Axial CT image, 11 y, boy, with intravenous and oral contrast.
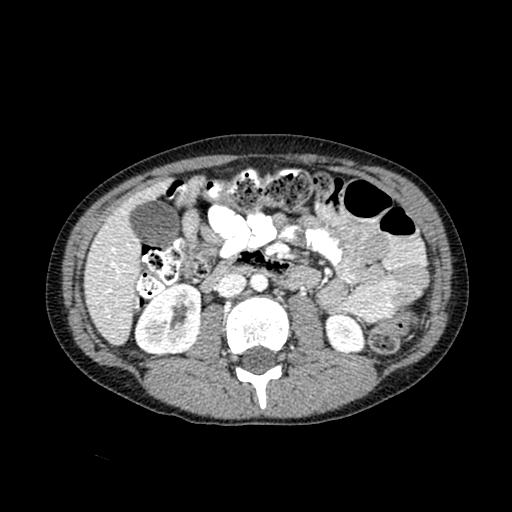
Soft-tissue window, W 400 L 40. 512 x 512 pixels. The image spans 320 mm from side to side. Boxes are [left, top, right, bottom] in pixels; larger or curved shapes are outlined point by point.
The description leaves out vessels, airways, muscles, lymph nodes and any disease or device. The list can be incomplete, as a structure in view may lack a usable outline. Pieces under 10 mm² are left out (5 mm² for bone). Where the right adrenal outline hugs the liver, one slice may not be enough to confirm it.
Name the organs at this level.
Spinal canal, liver, gallbladder, duodenum, small intestine, large intestine, right kidney and left kidney.
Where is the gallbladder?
At [130, 202, 178, 245].
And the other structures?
Spinal canal: [242, 349, 274, 373]
Liver: outline 168,178 173,181 163,193 138,203 127,216 127,223 140,245 141,265 133,287 132,317 127,337 123,343 113,344 96,326 86,302 84,280 88,252 94,237 115,208 134,194
Duodenum: outline 247,248 258,249 268,257 286,261 289,264 289,272 285,281 279,283 261,272 242,273 239,271 226,271 209,291 204,292 202,290 200,287 201,284 218,265
Small intestine: outline 200,174 206,175 195,204 200,225 208,223 207,212 212,205 229,208 243,217 277,212 298,217 304,208 314,215 314,199 327,199 332,195 337,174 376,184 410,214 421,232 429,267 425,293 391,317 367,324 350,313 327,313 318,306 315,297 333,279 335,269 314,251 272,239 260,247 244,246 221,258 220,249 201,236 197,241 186,239 180,228 183,209 160,198 174,181; [282, 264, 321, 292]
Large intestine: outline 178,236 188,242 213,245 217,251 213,266 197,285 186,279 180,279 163,288 137,314 135,289 143,269 141,245 157,248 167,247; outline 248,166 255,167 259,177 293,167 300,167 310,175 323,171 331,176 333,189 326,197 313,194 303,206 293,211 267,206 249,214 243,214 228,205 210,203 202,197 202,187 208,179 229,179; [368, 311, 416, 355]
Right kidney: outline 176,284 187,284 199,292 200,312 197,335 192,344 180,352 145,351 138,344 135,335 140,316 153,298
Left kidney: [325, 315, 363, 353]
Bones: outline 256,297 267,298 276,302 283,309 288,322 288,334 278,350 273,350 258,343 239,353 234,353 228,344 226,329 228,314 240,303; outline 276,366 280,366 281,375 278,378 270,379 267,382 265,388 266,403 265,407 262,408 260,406 256,389 253,384 248,381 241,381 237,376 236,369 240,368 255,375 261,375
Skin surface: outline 228,134 297,134 353,146 410,170 439,198 455,226 465,255 469,281 467,308 461,327 446,353 412,386 363,411 320,423 211,425 157,413 113,393 86,375 63,350 48,318 46,275 56,238 73,210 105,180 144,158 189,142